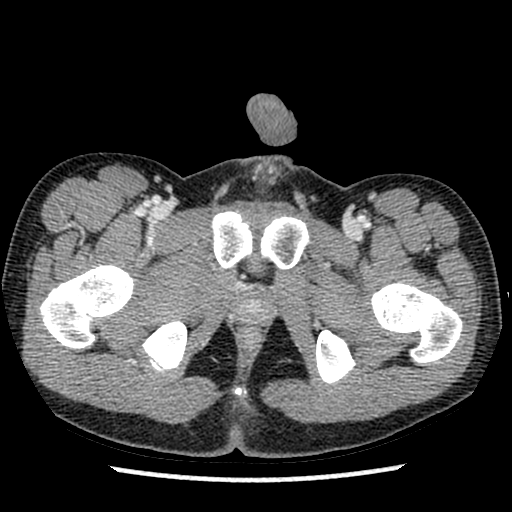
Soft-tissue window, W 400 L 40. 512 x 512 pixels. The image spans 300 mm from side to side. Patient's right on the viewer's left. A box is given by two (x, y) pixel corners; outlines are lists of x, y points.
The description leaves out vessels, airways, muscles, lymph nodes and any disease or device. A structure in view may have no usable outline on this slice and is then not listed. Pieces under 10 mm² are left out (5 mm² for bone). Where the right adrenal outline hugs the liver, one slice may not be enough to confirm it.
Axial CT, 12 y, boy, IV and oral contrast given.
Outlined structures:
| Label | Position |
|---|---|
| Right proximal femur | outline (100, 266) (114, 266) (126, 272) (132, 280) (131, 294) (119, 309) (90, 318) (90, 329) (95, 334) (91, 345) (84, 348) (65, 346) (47, 327) (41, 314) (41, 306) (52, 290) |
| Prostate | (235, 284)-(271, 319) |
| Urinary bladder | (247, 254)-(265, 276) |
| Left proximal femur | outline (392, 284) (402, 284) (427, 294) (457, 314) (461, 322) (459, 334) (447, 353) (431, 361) (417, 361) (409, 355) (409, 352) (420, 344) (421, 332) (395, 331) (380, 324) (372, 309) (371, 301) (378, 291) |
| Other bones | (142, 321)-(187, 370); (212, 211)-(252, 268); (260, 216)-(308, 269); (315, 330)-(355, 383) |
| Skin surface | outline (260, 94) (276, 97) (289, 109) (296, 129) (287, 151) (296, 161) (323, 177) (350, 184) (381, 174) (426, 176) (448, 186) (469, 207) (489, 242) (501, 301) (497, 339) (478, 381) (456, 405) (413, 427) (368, 445) (313, 457) (275, 460) (236, 454) (208, 459) (180, 457) (127, 447) (74, 427) (55, 413) (34, 383) (16, 344) (1, 298) (1, 265) (28, 195) (53, 167) (82, 154) (133, 154) (182, 174) (255, 154) (262, 144) (248, 117) (248, 105) |